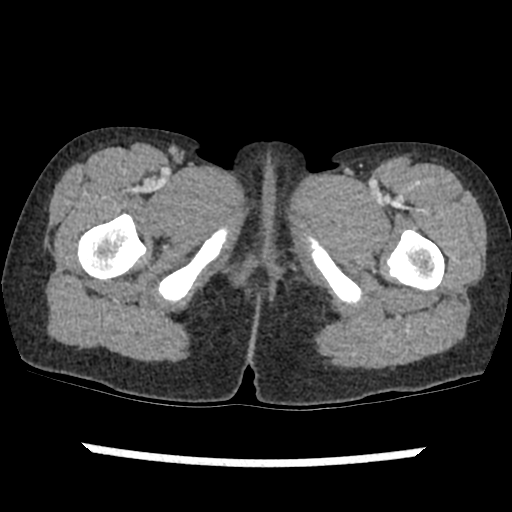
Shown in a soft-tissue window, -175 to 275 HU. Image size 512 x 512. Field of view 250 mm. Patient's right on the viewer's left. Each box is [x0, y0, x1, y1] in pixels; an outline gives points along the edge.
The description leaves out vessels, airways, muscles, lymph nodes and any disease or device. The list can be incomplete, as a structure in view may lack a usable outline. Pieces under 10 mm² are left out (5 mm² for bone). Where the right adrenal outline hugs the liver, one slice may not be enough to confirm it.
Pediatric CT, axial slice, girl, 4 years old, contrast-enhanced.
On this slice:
Right proximal femur: outline 123,214 127,214 131,218 144,251 128,270 108,278 94,277 80,263 78,256 79,241 91,228 109,222; 7.2 cm²
Left proximal femur: [387, 229, 444, 289]; 5.9 cm²
Other bones: outline 221,229 224,229 226,234 219,253 201,269 184,296 175,301 166,299 159,292 158,288 160,282 170,274 186,266 194,258 205,241; outline 310,238 315,240 325,250 338,269 360,289 361,293 357,301 344,301 332,289 328,281 314,262 312,257 313,249 311,247 312,243 310,241
Skin surface: outline 109,127 143,127 181,134 194,142 209,159 219,163 229,161 244,147 262,141 289,144 315,166 327,164 350,148 382,142 435,144 465,156 488,178 510,217 510,301 486,363 469,377 421,392 388,393 345,403 312,406 271,404 249,389 242,389 222,401 208,403 149,399 32,365 18,348 1,300 1,263 24,204 47,164 78,136